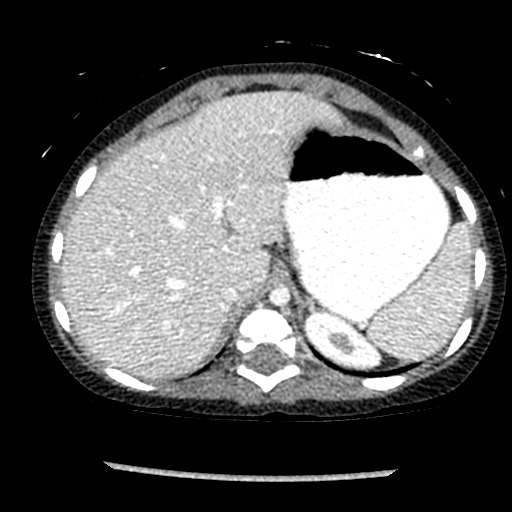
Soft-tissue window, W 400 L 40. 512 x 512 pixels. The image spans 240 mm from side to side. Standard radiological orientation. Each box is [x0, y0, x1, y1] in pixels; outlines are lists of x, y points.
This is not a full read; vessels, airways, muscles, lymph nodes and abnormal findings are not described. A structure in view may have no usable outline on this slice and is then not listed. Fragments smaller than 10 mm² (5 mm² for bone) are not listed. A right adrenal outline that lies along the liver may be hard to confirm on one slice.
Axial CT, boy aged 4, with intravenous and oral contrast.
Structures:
- Spinal canal: [254, 347, 282, 373]
- Liver: outline 258,93 309,96 329,104 344,118 339,133 311,126 294,143 283,181 281,239 261,243 270,254 263,279 232,302 210,347 190,369 154,377 128,371 95,356 81,344 72,328 62,289 66,245 72,223 85,197 115,163 150,136 188,120 197,109 212,102
- Spleen: outline 461,221 465,224 469,240 468,278 459,317 445,344 433,355 420,360 397,356 376,345 369,334 375,315 421,279 442,251 452,227
- Stomach: outline 312,129 332,136 356,134 391,144 424,169 447,200 447,229 433,256 400,292 365,321 354,321 321,305 300,281 294,265 285,220 285,184 294,150 300,139
- Left adrenal gland: [305, 294, 314, 312]
- Left kidney: outline 318,313 330,313 346,320 373,347 379,355 380,361 372,367 351,368 321,353 308,339 305,332 307,318
- Skeleton: [52, 232, 63, 261]; [54, 302, 69, 330]; [76, 167, 95, 196]; [105, 367, 153, 390]; [237, 309, 295, 356]; outline 241,365 243,365 247,369 250,369 264,376 269,376 288,365 296,366 299,369 299,372 295,375 279,381 269,390 264,391 255,382 238,373 238,368; [363, 376, 404, 390]; [446, 319, 471, 355]; [455, 187, 476, 223]; [475, 249, 486, 287]
- Outer skin contour: outline 280,61 328,65 382,90 425,120 471,172 492,208 510,268 507,294 487,349 470,374 454,389 439,397 344,420 281,414 254,419 208,416 137,407 88,390 73,377 52,349 39,323 32,297 31,268 36,236 62,178 82,150 109,123 177,80 223,64